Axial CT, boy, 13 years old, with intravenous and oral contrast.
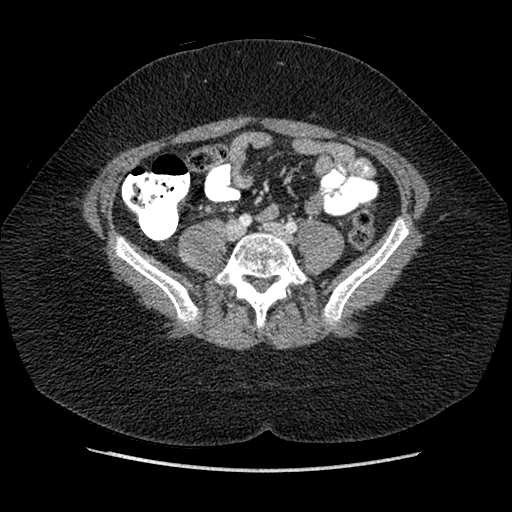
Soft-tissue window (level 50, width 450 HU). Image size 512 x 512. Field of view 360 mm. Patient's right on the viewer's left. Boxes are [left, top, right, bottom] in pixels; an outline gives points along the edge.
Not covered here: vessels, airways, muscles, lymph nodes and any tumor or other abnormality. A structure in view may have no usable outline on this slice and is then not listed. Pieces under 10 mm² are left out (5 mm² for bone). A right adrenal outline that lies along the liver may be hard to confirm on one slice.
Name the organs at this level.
Small bowel and large bowel.
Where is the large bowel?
Outline 214,142 229,148 227,159 205,172 190,171 188,190 175,205 178,217 175,230 164,239 148,237 140,226 137,213 122,197 122,185 130,170 136,165 148,167 161,153 169,152 183,158 190,150; outline 361,208 367,209 372,213 372,225 375,232 372,240 367,246 362,249 355,249 349,243 348,234 352,227 353,215 357,210.
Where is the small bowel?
Outline 247,131 267,133 273,140 271,144 259,148 255,148 249,144 244,151 245,157 239,172 242,175 250,175 253,177 251,185 248,188 240,188 240,196 235,200 215,201 208,198 204,191 206,176 212,169 227,164 230,161 230,149 233,140; outline 272,202 274,202 277,205 279,209 279,215 276,218 266,222 261,223 256,221 253,217 254,215 261,212; outline 294,138 346,144 354,149 356,156 367,158 376,169 373,179 379,187 373,199 375,208 360,205 341,216 331,215 323,210 318,214 307,213 304,209 305,200 318,189 321,181 314,171 319,155 295,151 292,147.
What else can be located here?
Bone: outline 120,237 138,255 158,270 175,280 186,290 188,297 197,309 197,313 193,319 185,321 178,317 176,308 169,296 156,283 117,254 117,239; outline 253,234 267,234 282,240 305,277 301,283 292,281 286,286 285,296 271,303 260,326 257,324 255,309 245,298 239,298 236,295 236,287 231,283 226,284 216,280 227,265 237,244 246,236 with a hole 243,274 263,277 278,274 280,278 263,293 259,293 242,280; outline 400,219 403,221 408,231 407,235 385,262 354,289 343,305 340,316 336,320 331,317 327,317 325,315 325,308 334,290 341,282 362,266 379,250 389,236 395,223
Body surface (skin): outline 241,38 305,40 368,63 396,84 467,155 498,193 509,213 510,294 491,354 475,386 463,400 413,429 384,439 347,445 292,443 267,433 226,447 189,449 154,445 102,429 49,401 36,386 20,354 1,294 1,225 10,211 89,110 133,72 180,50